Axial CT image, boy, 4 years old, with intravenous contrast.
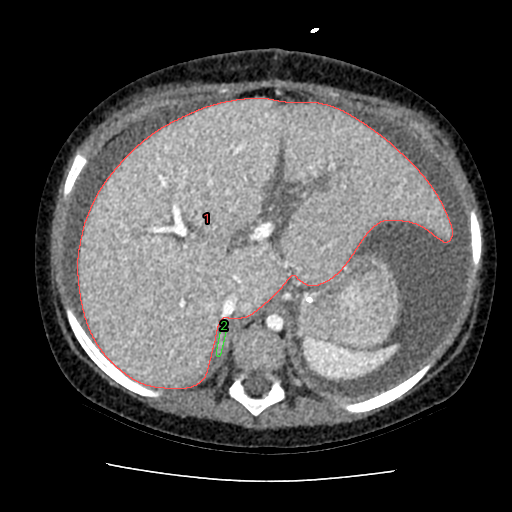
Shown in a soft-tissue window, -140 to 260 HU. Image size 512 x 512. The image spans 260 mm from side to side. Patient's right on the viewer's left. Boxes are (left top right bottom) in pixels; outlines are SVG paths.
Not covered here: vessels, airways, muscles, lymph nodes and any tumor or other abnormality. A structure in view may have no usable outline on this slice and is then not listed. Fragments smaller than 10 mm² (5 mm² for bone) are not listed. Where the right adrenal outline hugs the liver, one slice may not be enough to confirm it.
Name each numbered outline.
1: liver
2: right adrenal gland
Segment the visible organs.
Liver: outline M244 98L318 102L343 110L363 122L389 141L425 177L443 205L452 236L443 242L415 223L381 221L366 234L342 269L329 280L307 285L292 275L252 314L241 318L224 317L217 327L207 372L199 383L186 388L145 385L126 375L104 355L86 323L77 275L84 222L106 179L144 139L198 109Z
Right adrenal gland: (216 320 227 356)
Spinal canal: (247 376 266 394)
Stomach: outline M363 252L381 257L395 278L401 308L392 333L374 348L351 347L308 334L298 336L300 294L339 277L354 256Z
Spleen: outline M303 337L359 350H376L392 344H398L399 347L386 363L374 371L358 378L336 381L324 378L309 368L301 349Z
Bones: (64 155 86 193); outline M69 310L92 343L110 363L130 380L146 389L157 393V395L148 396L136 393L118 383L101 369L88 355L76 337L68 317Z; outline M237 380H239L243 388V392L251 399H263L269 393L276 382L283 390V397L279 401L264 408L257 415H254L243 404L230 394L229 389Z; outline M426 366H428V368L423 375L399 397L367 411L353 412L346 408V406L348 405L368 400L399 385Z; (470 212 481 263)
Skin surface: outline M258 48L310 52L348 62L385 76L425 99L448 120L469 150L485 189L495 235V283L491 308L475 362L457 391L438 405L389 427L311 447L244 448L202 443L155 431L94 404L72 386L60 369L46 337L36 289L34 245L42 191L58 152L82 119L111 94L147 74L204 56Z